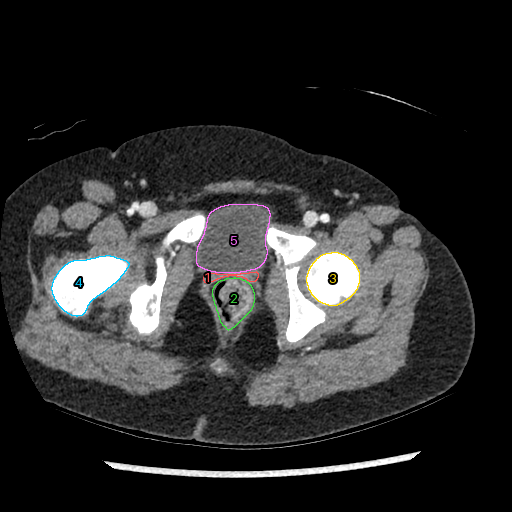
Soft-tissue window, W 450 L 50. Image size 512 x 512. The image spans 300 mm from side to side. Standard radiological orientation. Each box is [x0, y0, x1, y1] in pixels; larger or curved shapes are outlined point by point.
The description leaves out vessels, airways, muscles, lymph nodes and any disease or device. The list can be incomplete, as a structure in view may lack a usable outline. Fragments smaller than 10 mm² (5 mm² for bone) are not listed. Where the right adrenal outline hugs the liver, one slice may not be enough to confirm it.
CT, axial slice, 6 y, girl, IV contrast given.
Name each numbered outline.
1: uterus and cervix
2: rectum
3: left femoral head
4: right proximal femur
5: urinary bladder
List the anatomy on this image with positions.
[{"structure": "urinary bladder", "location": ["outline 228,204 257,204 269,210 269,223 265,235 267,254 264,262 255,269 215,272 204,269 196,263 197,246 204,233 209,213"]},
{"structure": "rectum", "location": ["[212, 277, 254, 330]"]},
{"structure": "uterus and cervix", "location": ["outline 256,271 258,273 258,277 255,281 249,281 241,276 235,275 224,276 208,283 204,282 203,280 203,275 205,272 217,274 239,274"]},
{"structure": "right proximal femur", "location": ["outline 105,255 126,260 129,265 115,283 89,303 82,315 71,315 64,311 54,299 51,290 53,279 58,271 70,261"]},
{"structure": "left femoral head", "location": ["[306, 252, 359, 305]"]},
{"structure": "other bones", "location": ["outline 160,257 163,260 163,265 166,271 166,279 160,300 159,322 157,327 151,332 140,333 130,321 129,316 132,308 129,300 130,296 138,286 143,284 150,286 155,281 157,273 156,260", "outline 196,215 203,216 204,227 200,236 195,241 186,242 181,239 175,239 167,245 165,244 164,241 168,234 176,225", "outline 271,227 289,234 302,235 310,238 315,242 315,245 300,260 286,265 284,263 283,258 280,255 278,257 279,255 267,242 266,237 268,229", "outline 294,266 299,266 296,276 299,290 306,299 325,313 325,318 303,337 295,342 291,342 285,335 290,316 285,271 287,268 289,269"]},
{"structure": "skin surface", "location": ["outline 201,124 259,130 305,150 349,162 387,186 403,207 446,246 467,284 475,322 469,357 460,376 448,390 411,409 372,423 323,437 273,446 217,445 149,435 68,411 41,393 20,354 1,298 1,214 9,198 35,173 74,154 117,146 158,130"]}]